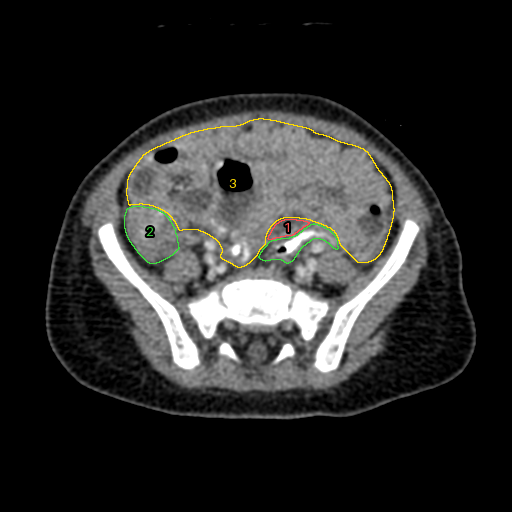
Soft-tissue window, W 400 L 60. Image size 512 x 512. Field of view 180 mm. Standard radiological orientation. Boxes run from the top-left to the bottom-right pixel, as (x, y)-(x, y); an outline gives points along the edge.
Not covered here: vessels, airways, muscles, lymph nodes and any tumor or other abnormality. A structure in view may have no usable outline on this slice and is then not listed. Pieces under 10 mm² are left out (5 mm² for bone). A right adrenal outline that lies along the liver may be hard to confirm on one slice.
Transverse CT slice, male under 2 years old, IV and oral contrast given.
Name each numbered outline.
1: bladder
2: large bowel
3: small bowel
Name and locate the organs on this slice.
Small bowel: outline (258, 118) (306, 127) (368, 152) (391, 186) (394, 208) (387, 239) (375, 259) (357, 262) (340, 245) (329, 227) (305, 218) (284, 217) (270, 227) (265, 244) (257, 255) (246, 265) (237, 267) (220, 257) (222, 249) (219, 243) (208, 234) (197, 229) (179, 230) (166, 212) (152, 205) (128, 204) (128, 176) (149, 150) (190, 132) (235, 126)
Large bowel: outline (132, 206) (154, 208) (163, 212) (169, 218) (175, 229) (179, 247) (172, 255) (159, 262) (149, 263) (137, 252) (129, 241) (124, 228) (126, 209); outline (313, 223) (329, 229) (335, 235) (338, 246) (337, 249) (333, 248) (322, 239) (314, 238) (304, 245) (294, 259) (288, 263) (280, 259) (271, 259) (265, 261) (258, 257) (262, 249) (269, 241) (294, 236)
Bladder: (267, 219)-(309, 239)
Bone: outline (108, 223) (112, 225) (119, 247) (132, 269) (154, 292) (173, 306) (178, 313) (183, 329) (197, 350) (199, 362) (192, 368) (186, 369) (174, 361) (170, 341) (158, 313) (106, 253) (98, 231); outline (244, 279) (280, 282) (289, 287) (292, 299) (299, 291) (315, 301) (324, 302) (327, 310) (316, 323) (313, 335) (305, 339) (301, 327) (290, 317) (274, 324) (242, 323) (224, 317) (216, 323) (213, 334) (206, 337) (190, 312) (189, 304) (214, 291) (224, 306) (221, 295) (224, 287); (276, 344)-(293, 361); outline (407, 220) (414, 222) (418, 230) (404, 261) (365, 303) (357, 315) (345, 341) (337, 366) (329, 371) (321, 371) (315, 366) (316, 354) (330, 332) (336, 312) (377, 276) (397, 245)
Body surface (skin): outline (251, 91) (304, 92) (339, 102) (389, 137) (426, 177) (457, 240) (475, 326) (472, 353) (453, 378) (432, 389) (354, 415) (215, 419) (170, 414) (115, 399) (83, 385) (61, 364) (46, 330) (45, 299) (56, 239) (79, 183) (116, 144) (161, 112) (200, 98)